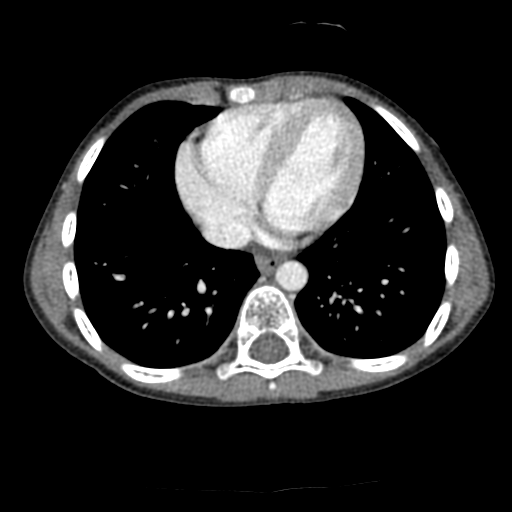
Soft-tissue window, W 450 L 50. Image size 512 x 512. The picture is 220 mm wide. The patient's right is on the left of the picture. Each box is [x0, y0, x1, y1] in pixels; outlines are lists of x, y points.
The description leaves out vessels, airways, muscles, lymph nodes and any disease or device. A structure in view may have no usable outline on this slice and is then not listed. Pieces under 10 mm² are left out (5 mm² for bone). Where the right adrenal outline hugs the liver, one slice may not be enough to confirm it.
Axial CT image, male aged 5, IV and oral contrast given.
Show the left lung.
Outline 350,100 363,104 382,118 415,155 431,187 444,233 443,286 433,315 414,341 397,351 378,356 350,355 324,347 305,327 296,308 296,299 310,279 310,270 301,255 317,244 352,207 364,176 364,130 348,104 with a hole 334,290 352,297 362,312 359,314 338,303 330,304 328,298.
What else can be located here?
- Right lung: outline 158,102 205,106 216,111 212,117 194,126 177,146 173,161 174,188 184,213 200,236 216,248 250,255 257,272 220,344 204,357 171,366 151,366 135,361 102,338 86,310 75,258 78,210 88,174 114,132 133,114 with a hole 200,278 207,286 203,295 196,290
- Heart: outline 316,97 341,102 354,116 361,131 361,173 348,205 327,227 294,251 223,247 208,241 184,205 176,182 176,159 184,141 196,129 232,108
- Vertebral canal: [253, 335, 285, 363]
- Esophagus: [260, 257, 279, 270]
- Bone: [61, 213, 75, 246]; [62, 262, 78, 298]; [74, 309, 101, 350]; [77, 139, 103, 181]; [122, 364, 179, 383]; outline 263,286 273,286 287,300 297,328 299,352 305,360 315,361 321,365 319,373 287,369 271,378 253,371 239,371 223,379 218,375 218,371 224,365 231,364 238,356 237,331 246,299 252,291 with a hole 267,330 281,336 290,349 290,354 275,364 264,364 252,360 247,355 251,342 261,332; [230, 88, 254, 103]; [352, 356, 405, 372]; outline 376,107 384,109 397,118 412,134 417,142 418,149 416,150 409,145 380,114; [424, 302, 449, 345]; [436, 188, 453, 221]; [445, 245, 459, 284]
- Body surface (skin): outline 300,70 340,74 374,90 410,116 440,150 473,210 493,267 492,297 472,331 430,367 383,389 326,401 237,407 187,405 138,395 111,382 62,348 46,332 31,309 24,288 24,267 44,210 70,159 91,130 120,102 152,84 189,77 247,78